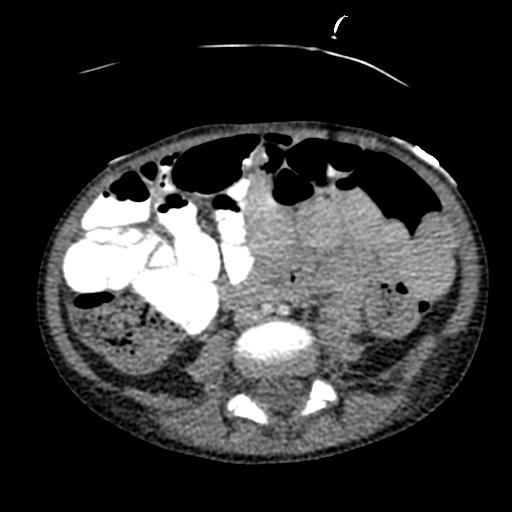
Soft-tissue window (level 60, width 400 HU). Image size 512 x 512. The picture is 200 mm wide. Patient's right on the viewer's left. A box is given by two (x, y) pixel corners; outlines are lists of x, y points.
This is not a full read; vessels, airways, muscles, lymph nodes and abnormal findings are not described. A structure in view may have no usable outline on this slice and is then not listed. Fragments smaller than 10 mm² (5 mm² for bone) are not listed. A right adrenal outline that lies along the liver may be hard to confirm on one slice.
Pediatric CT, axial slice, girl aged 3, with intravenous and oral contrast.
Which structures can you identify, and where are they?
- Small intestine: outline (264, 131) (304, 132) (364, 144) (397, 156) (424, 175) (443, 198) (454, 234) (454, 271) (446, 294) (439, 298) (428, 297) (393, 279) (382, 264) (377, 247) (365, 242) (344, 242) (332, 248) (279, 248) (261, 255) (241, 282) (227, 279) (220, 282) (218, 316) (198, 335) (185, 332) (134, 292) (82, 293) (68, 287) (61, 272) (66, 250) (84, 212) (112, 180) (138, 164) (192, 144); 74.3 cm²
- Large intestine: outline (109, 294) (139, 300) (185, 335) (155, 371) (144, 375) (123, 373) (92, 353) (77, 336) (64, 298); outline (344, 245) (373, 247) (383, 270) (393, 280) (431, 303) (429, 314) (410, 333) (399, 339) (385, 340) (375, 336) (366, 326) (338, 325) (325, 318) (308, 298) (283, 299) (242, 311) (229, 306) (223, 284) (227, 282) (235, 286) (245, 283) (262, 258) (279, 252) (332, 253); 27.1 cm²
- Bones: (228, 395)-(266, 423); (236, 321)-(311, 359); (302, 381)-(335, 413)
- Skin surface: outline (290, 121) (321, 122) (404, 142) (418, 157) (440, 166) (453, 181) (475, 219) (489, 270) (485, 321) (475, 354) (463, 378) (436, 409) (414, 425) (357, 449) (295, 463) (244, 465) (204, 459) (157, 447) (115, 427) (89, 409) (68, 388) (52, 364) (40, 333) (36, 313) (38, 272) (44, 249) (60, 216) (74, 197) (105, 170) (184, 130) (212, 124)